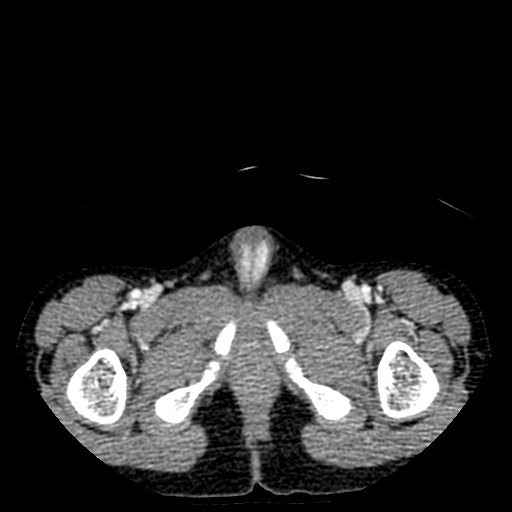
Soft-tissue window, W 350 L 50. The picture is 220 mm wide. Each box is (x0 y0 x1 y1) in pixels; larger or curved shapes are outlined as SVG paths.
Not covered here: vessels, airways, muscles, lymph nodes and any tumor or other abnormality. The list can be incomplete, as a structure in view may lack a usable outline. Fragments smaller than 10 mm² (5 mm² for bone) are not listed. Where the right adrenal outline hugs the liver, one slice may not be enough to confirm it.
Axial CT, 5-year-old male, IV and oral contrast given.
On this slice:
| Structure | Location |
|---|---|
| Right proximal femur | outline M105 349L116 355L125 375L126 395L123 410L112 423H101L90 419L82 414L68 397V387L76 371L95 353Z |
| Left proximal femur | outline M394 342L406 344L425 362L436 382V390L431 399L420 409L401 417H392L384 411L378 383L379 362L387 347Z |
| Other bones | outline M211 362H216L219 367L213 373L214 378L198 393L184 418L175 423L162 419L155 410V404L157 400L179 388H186L200 382L204 376V372L211 369Z; (215 323 235 355); (268 321 289 352); outline M291 358L300 368L302 376L308 381L330 388L347 398L350 405L348 412L338 419H328L323 416L317 410L306 391L290 376L291 374L287 370L286 363Z |
| Skin surface | outline M248 226L275 230L332 262L395 260L440 268L458 278L478 304L487 331L489 351L472 391L448 424L425 447L393 471L365 486L328 495L251 493L228 498L181 497L157 491L118 471L86 447L55 414L26 367L19 347L22 321L32 300L54 278L93 266H172L226 234Z |